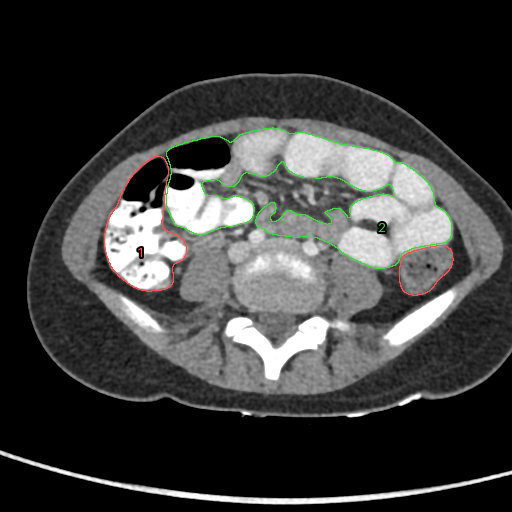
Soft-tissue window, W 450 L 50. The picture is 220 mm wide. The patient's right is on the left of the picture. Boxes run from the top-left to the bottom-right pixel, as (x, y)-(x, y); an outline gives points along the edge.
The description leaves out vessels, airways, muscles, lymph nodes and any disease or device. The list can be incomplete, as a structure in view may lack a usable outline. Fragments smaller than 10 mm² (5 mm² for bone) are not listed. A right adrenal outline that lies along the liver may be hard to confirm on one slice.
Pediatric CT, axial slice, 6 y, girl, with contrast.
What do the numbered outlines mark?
1: large intestine
2: small intestine
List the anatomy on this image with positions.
[{"structure": "small intestine", "location": ["outline (272, 127) (377, 150) (396, 162) (406, 164) (428, 182) (435, 204) (449, 216) (450, 238) (443, 243) (405, 251) (395, 265) (374, 268) (316, 237) (269, 233) (258, 227) (255, 219) (270, 202) (274, 202) (276, 207) (270, 216) (272, 221) (286, 210) (291, 210) (327, 224) (331, 222) (324, 212) (327, 210) (340, 208) (349, 217) (349, 208) (357, 200) (383, 193) (394, 194) (389, 184) (365, 191) (333, 176) (299, 176) (289, 171) (282, 161) (266, 176) (244, 173) (234, 186) (224, 185) (216, 179) (202, 183) (208, 195) (223, 198) (236, 195) (250, 200) (254, 211) (249, 221) (201, 235) (175, 225) (166, 206) (171, 173) (166, 151) (178, 144) (209, 136) (220, 136) (230, 142) (239, 134)"]},
{"structure": "large intestine", "location": ["outline (154, 156) (163, 157) (168, 166) (162, 226) (185, 241) (186, 254) (173, 265) (173, 282) (169, 287) (146, 291) (133, 287) (112, 269) (105, 252) (104, 233) (108, 218) (129, 178)", "outline (436, 245) (445, 245) (450, 248) (453, 260) (449, 270) (425, 293) (412, 295) (404, 292) (399, 282) (399, 266) (402, 256) (413, 250)"]},
{"structure": "skeleton", "location": ["(125, 300)-(158, 329)", "outline (314, 317) (319, 317) (327, 323) (323, 340) (315, 348) (303, 349) (292, 354) (285, 361) (278, 376) (274, 379) (266, 376) (264, 362) (251, 346) (236, 341) (226, 332) (228, 323) (231, 320) (247, 318) (251, 325) (273, 347) (277, 348) (290, 338) (301, 324)", "(250, 258)-(269, 271)", "(278, 255)-(309, 277)", "outline (447, 292) (453, 293) (451, 302) (429, 325) (400, 344) (395, 345) (386, 338) (386, 335) (399, 322) (416, 310)"]},
{"structure": "outer skin contour", "location": ["outline (258, 72) (328, 76) (393, 102) (431, 130) (510, 201) (511, 355) (510, 360) (488, 378) (456, 395) (417, 401) (361, 416) (256, 417) (169, 401) (116, 398) (79, 382) (50, 357) (30, 318) (27, 273) (36, 235) (57, 195) (110, 139) (165, 95) (201, 80)"]}]